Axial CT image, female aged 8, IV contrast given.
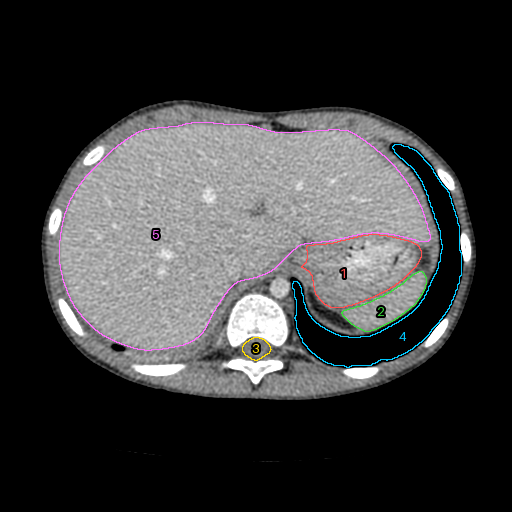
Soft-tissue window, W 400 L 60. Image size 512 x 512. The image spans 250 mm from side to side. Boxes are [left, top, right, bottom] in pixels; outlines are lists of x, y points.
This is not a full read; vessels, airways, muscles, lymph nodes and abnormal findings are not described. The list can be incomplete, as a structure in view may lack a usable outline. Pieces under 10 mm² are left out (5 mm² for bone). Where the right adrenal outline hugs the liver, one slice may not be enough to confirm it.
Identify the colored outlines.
1: stomach
2: spleen
3: spinal canal
4: left lung
5: liver
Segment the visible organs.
- Liver: outline 191,122 248,124 275,132 348,130 373,146 400,172 422,208 430,239 418,241 372,232 301,244 271,271 235,283 216,307 203,332 194,340 151,350 116,342 95,330 77,311 67,293 59,264 64,213 84,177 118,144 144,129
- Spinal canal: [242, 337, 271, 360]
- Esophagus: [287, 247, 305, 264]
- Left lung: outline 394,144 416,150 449,192 459,225 459,283 445,314 412,349 371,365 333,365 317,357 302,342 294,318 293,281 301,287 308,313 321,326 341,336 369,336 397,322 419,304 440,260 440,231 428,196 414,170 394,152
- Stomach: outline 368,234 392,236 417,244 421,250 418,263 402,280 373,297 344,307 324,304 315,294 312,276 301,267 307,258 306,246
- Spleen: outline 418,271 422,271 426,277 425,288 416,303 394,320 376,329 364,331 351,324 342,315 341,312 343,310 359,306 382,296
- Bones: [49, 209, 61, 233]; [58, 299, 82, 334]; [83, 146, 103, 165]; [135, 364, 182, 376]; [227, 294, 287, 345]; outline 234,359 243,359 246,361 249,360 254,363 266,360 278,360 282,363 282,366 277,370 265,373 258,382 254,383 244,371 240,369 234,369 227,365 230,361; [345, 367, 377, 378]; [425, 319, 448, 346]; [438, 169, 454, 189]; [460, 233, 470, 261]
- Skin surface: outline 170,100 196,100 259,111 352,107 388,118 418,138 453,174 473,244 465,293 455,322 442,344 420,364 381,385 340,396 301,400 213,398 165,391 119,377 80,352 59,325 46,292 42,228 48,206 67,169 89,142 126,115